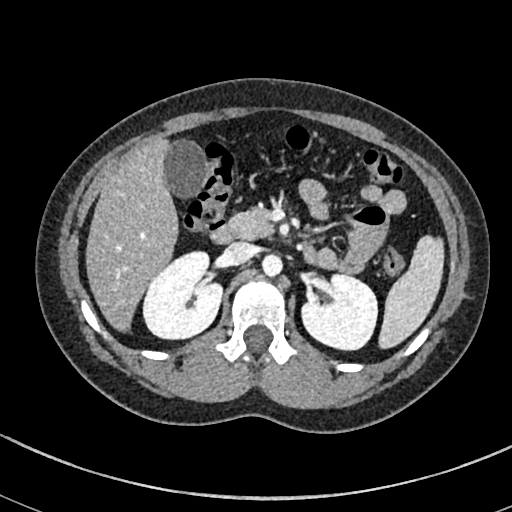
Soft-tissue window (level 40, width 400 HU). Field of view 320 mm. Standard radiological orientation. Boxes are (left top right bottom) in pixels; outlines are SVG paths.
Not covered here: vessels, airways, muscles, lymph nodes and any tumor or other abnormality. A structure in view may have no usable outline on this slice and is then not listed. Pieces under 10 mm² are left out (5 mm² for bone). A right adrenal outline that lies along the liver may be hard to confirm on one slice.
Transverse CT slice, 10-year-old female, with contrast.
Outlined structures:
- Liver: outline M164 137L169 142L159 159V174L175 207L177 238L171 257L147 284L131 323L123 332L107 321L90 288L85 263L88 232L100 195L113 172L134 152Z
- Right kidney: outline M195 250L205 251L209 264L195 284L185 307L189 308L193 304L204 286L216 282L222 287L217 313L206 328L194 335L182 339L158 337L148 329L143 318L142 304L146 291L152 280L170 262Z
- Gallbladder: (160 138 206 199)
- Large intestine: outline M210 141L222 143L230 149L235 158V176L232 193L224 212L225 221L206 235L186 233L180 228V215L206 181L208 161L203 146Z; (284 124 310 150); (361 147 406 185); (382 244 405 276)
- Duodenum: (208 224 234 245)
- Pancreas: (228 206 274 241)
- Spinal canal: (244 324 272 351)
- Small intestine: (297 178 329 220); outline M370 183L382 187L384 194L391 189L401 190L406 195L407 206L401 213L390 216L387 236L363 270L349 274L305 263L301 249L304 240L309 241L317 250L323 247L331 248L339 259L345 256L349 247L346 236L349 225L342 216L368 203L360 196L359 190Z
- Left kidney: outline M334 274H344L360 280L372 290L376 298L377 318L373 331L366 343L354 350L325 345L314 338L302 322L301 306L304 302L312 300L324 304L334 302L330 284V278Z
- Spleen: outline M426 234L442 236L444 240L443 272L437 296L425 319L410 336L390 348L381 349L377 341L386 296L393 283L408 269L419 239Z
- Bones: (82 301 99 331); (142 351 167 359); outline M259 281L272 285L283 299L285 314L283 336L295 353L281 364L275 360L268 349L273 334L263 323H253L244 330L242 337L246 348L235 359L229 360L216 348L218 344H224L232 337L234 330L232 306L237 292L246 284Z; (337 364 361 372); (405 329 428 354)
- Skin surface: outline M239 78H279L322 84L355 94L394 112L425 133L454 162L481 205L489 238V283L475 334L458 361L434 386L383 421L341 433L300 431L258 417L206 425H172L152 421L121 407L90 384L62 352L46 324L36 288V243L46 204L64 172L100 135L137 110L192 88Z